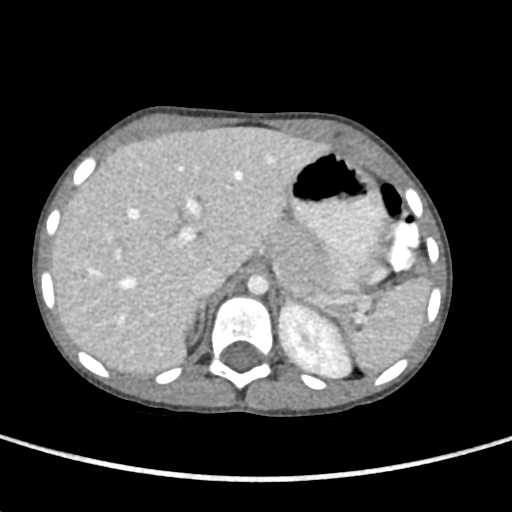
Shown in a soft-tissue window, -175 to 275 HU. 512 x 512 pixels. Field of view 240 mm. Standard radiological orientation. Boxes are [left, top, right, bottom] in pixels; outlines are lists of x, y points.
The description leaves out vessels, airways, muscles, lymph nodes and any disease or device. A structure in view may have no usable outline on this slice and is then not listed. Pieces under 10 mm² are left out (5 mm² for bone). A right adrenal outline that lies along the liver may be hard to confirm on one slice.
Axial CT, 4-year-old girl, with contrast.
Structures:
[{"structure": "spinal canal", "location": ["[228, 345, 253, 369]"]},
{"structure": "liver", "location": ["outline 221,127 265,128 324,144 328,150 307,160 294,172 283,201 283,219 270,227 254,253 228,274 205,268 194,276 185,357 156,373 134,374 115,369 82,349 62,321 53,282 54,243 62,217 81,185 120,148 163,134"]},
{"structure": "spleen", "location": ["outline 420,256 424,259 426,277 430,285 417,336 399,359 380,371 367,372 355,362 350,339 382,296 398,284 416,276 416,265"]},
{"structure": "stomach", "location": ["outline 329,152 347,158 373,179 384,214 379,256 363,283 362,291 356,295 340,296 328,291 329,278 322,257 288,211 288,191 298,170"]},
{"structure": "pancreas", "location": ["outline 279,222 285,222 294,226 307,238 317,253 323,267 326,279 326,287 324,289 291,283 282,277 270,247 270,232"]},
{"structure": "large intestine", "location": ["outline 383,181 395,185 405,199 419,228 420,241 414,264 409,271 389,277 368,287 366,281 380,259 386,239 386,209 380,191 380,183"]},
{"structure": "right adrenal gland", "location": ["[190, 298, 206, 343]"]},
{"structure": "left adrenal gland", "location": ["[280, 290, 291, 302]"]},
{"structure": "left kidney", "location": ["outline 288,302 305,305 336,328 351,363 351,370 345,376 333,378 313,373 300,367 288,356 278,333 280,313"]},
{"structure": "skeleton", "location": ["[41, 273, 54, 307]", "[47, 210, 59, 234]", "[74, 158, 95, 184]", "[78, 352, 108, 376]", "[156, 368, 180, 383]", "outline 233,298 250,299 262,305 268,315 271,334 271,346 267,353 245,339 237,339 229,343 219,353 217,358 219,361 239,374 263,364 269,368 267,375 253,379 241,387 210,370 215,359 212,334 218,312 224,303", "[301, 375, 325, 389]", "[375, 360, 406, 385]", "[406, 189, 422, 216]", "[427, 237, 438, 262]", "[427, 289, 440, 321]"]},
{"structure": "outer skin contour", "location": ["outline 154,106 334,114 363,125 399,155 435,206 451,258 451,297 445,322 427,359 408,381 381,399 325,415 269,417 241,413 190,413 149,407 112,395 89,382 65,360 46,329 34,292 32,251 40,213 62,172 87,145 126,116"]}]